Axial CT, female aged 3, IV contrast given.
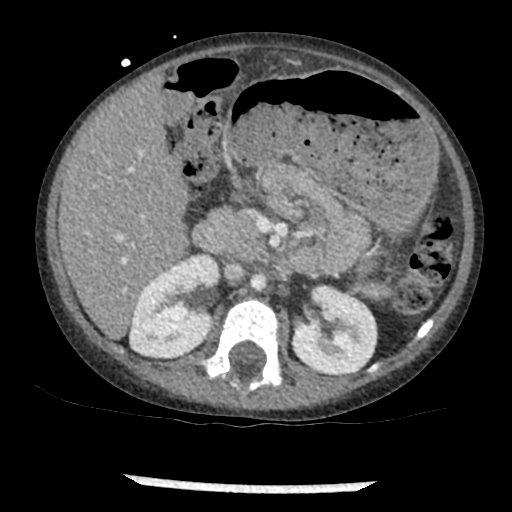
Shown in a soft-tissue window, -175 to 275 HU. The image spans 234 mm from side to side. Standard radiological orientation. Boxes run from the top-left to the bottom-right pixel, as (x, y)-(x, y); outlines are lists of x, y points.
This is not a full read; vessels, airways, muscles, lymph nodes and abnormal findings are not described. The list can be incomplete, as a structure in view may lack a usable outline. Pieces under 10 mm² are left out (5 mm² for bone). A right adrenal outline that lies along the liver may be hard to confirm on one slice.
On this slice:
| Structure | Location |
|---|---|
| Liver | outline (157, 74) (161, 75) (159, 101) (165, 153) (187, 196) (183, 222) (188, 235) (188, 251) (142, 284) (133, 301) (125, 334) (112, 340) (96, 326) (82, 306) (62, 260) (57, 233) (62, 183) (72, 151) (93, 117) (121, 93) |
| Right kidney | outline (197, 254) (211, 257) (219, 272) (218, 280) (213, 285) (194, 288) (184, 296) (184, 303) (189, 309) (209, 314) (211, 322) (207, 335) (190, 351) (170, 359) (148, 357) (134, 351) (129, 335) (141, 291) (168, 268) |
| Small intestine | outline (214, 54) (231, 56) (240, 63) (241, 71) (235, 84) (222, 91) (211, 93) (196, 102) (176, 124) (164, 125) (162, 123) (161, 86) (166, 76) (182, 62); outline (285, 158) (294, 161) (336, 199) (371, 222) (371, 237) (382, 257) (372, 275) (359, 278) (351, 269) (334, 277) (312, 278) (299, 272) (299, 257) (291, 244) (298, 226) (258, 203) (249, 188) (249, 179) (254, 172) |
| Large intestine | outline (213, 94) (219, 94) (222, 100) (219, 140) (221, 168) (206, 192) (199, 199) (191, 202) (170, 160) (167, 142) (191, 110); outline (439, 211) (449, 213) (453, 222) (455, 238) (453, 274) (428, 310) (414, 315) (402, 315) (392, 306) (394, 291) (402, 276) (410, 250) (428, 220) |
| Duodenum | outline (200, 219) (208, 220) (218, 231) (224, 247) (224, 252) (221, 256) (202, 249) (194, 243) (192, 238) (192, 231) (194, 224); outline (282, 246) (291, 247) (294, 250) (298, 260) (297, 270) (289, 277) (283, 277) (277, 274) (267, 267) (263, 261) (264, 257) (268, 253) |
| Pancreas | outline (221, 205) (234, 205) (245, 210) (259, 232) (265, 236) (267, 252) (261, 261) (247, 263) (234, 259) (226, 253) (224, 240) (219, 230) (206, 217) (206, 213) (210, 209); outline (361, 280) (380, 280) (384, 282) (391, 289) (390, 297) (385, 300) (373, 300) (361, 297) (354, 290) (354, 284) (357, 281) |
| Stomach | outline (331, 67) (356, 70) (402, 94) (422, 113) (437, 138) (439, 166) (425, 212) (420, 222) (399, 238) (390, 237) (367, 215) (330, 192) (293, 158) (283, 156) (265, 165) (249, 166) (237, 161) (230, 151) (226, 111) (231, 97) (241, 86) (265, 76) (304, 74) |
| Left kidney | outline (318, 284) (328, 284) (356, 298) (368, 308) (375, 320) (375, 349) (370, 359) (357, 371) (342, 375) (320, 373) (300, 360) (291, 347) (293, 317) (302, 312) (304, 303) (311, 299) (311, 289) |
| Skeleton | outline (250, 300) (256, 300) (268, 307) (276, 320) (275, 340) (277, 342) (278, 375) (281, 379) (277, 385) (269, 382) (260, 384) (254, 389) (250, 388) (253, 382) (260, 382) (263, 379) (262, 372) (267, 360) (264, 350) (251, 339) (239, 341) (230, 348) (228, 352) (230, 367) (224, 374) (211, 377) (204, 363) (218, 349) (220, 336) (230, 310) (236, 305); (418, 320)-(432, 337) |
| Outer skin contour | outline (236, 32) (314, 36) (349, 46) (387, 65) (415, 87) (445, 119) (463, 148) (477, 181) (483, 210) (481, 264) (470, 303) (455, 333) (444, 348) (402, 386) (363, 407) (334, 417) (267, 423) (185, 413) (138, 399) (108, 382) (81, 358) (58, 325) (42, 286) (36, 256) (38, 197) (50, 160) (72, 123) (114, 81) (145, 61) (199, 40) |